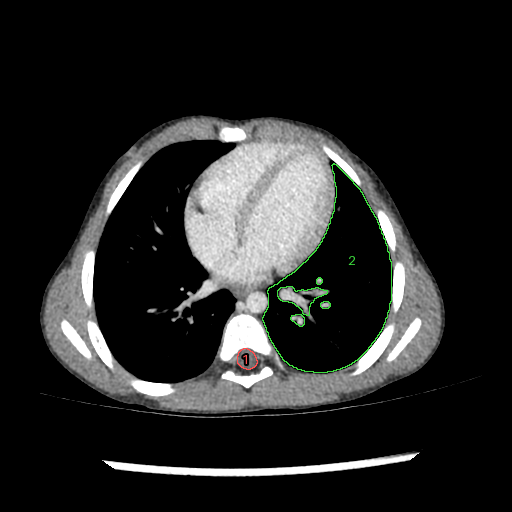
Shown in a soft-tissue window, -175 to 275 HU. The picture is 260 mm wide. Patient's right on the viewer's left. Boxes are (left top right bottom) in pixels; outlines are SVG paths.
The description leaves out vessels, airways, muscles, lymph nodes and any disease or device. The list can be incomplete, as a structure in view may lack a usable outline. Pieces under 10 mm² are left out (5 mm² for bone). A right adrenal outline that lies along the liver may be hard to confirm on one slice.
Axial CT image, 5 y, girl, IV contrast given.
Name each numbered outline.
1: spinal canal
2: left lung
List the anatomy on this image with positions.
- Right lung: outline M191 140H217L233 146L198 175L187 193L183 208L185 239L191 254L207 276L195 291L186 293L175 311L179 316L194 302L221 289L231 293L235 299L234 308L223 326L213 360L205 370L181 381H148L128 371L115 358L100 329L94 302L96 252L108 218L145 163L162 148Z
- Nipple region of the right breast: (125 147 135 156)
- Heart: outline M270 142L307 144L323 155L333 183L329 220L311 251L281 277L263 282L223 281L202 264L190 247L185 223L188 195L200 175L235 148Z
- Esophagus: (233 286 248 298)
- Spinal canal: (237 348 257 369)
- Left lung: outline M333 163L360 189L377 219L391 261V301L381 331L357 360L333 371H304L282 359L268 336L262 317L268 306V288L304 262L326 232L336 196Z with a hole M287 286L295 291L317 287L327 292L310 303L307 315L294 303L278 297L277 291Z with a hole M296 314L304 318L301 326L290 318Z
- Skeleton: outline M64 320L76 331L84 342L91 354L89 358L84 356L63 332L61 328V323Z; (81 251 93 305); outline M88 321L93 322L100 331L111 356V367H109L101 359L92 345L87 330Z; outline M138 163L140 164L136 172L116 203L108 212L107 206L114 190L126 174Z; (131 380 173 396); (220 127 245 141); (220 314 270 360); outline M265 367H268L271 370L272 374L253 383L249 387H245L240 383L224 379L222 377V374L228 371H231L235 375L239 376H249L252 374L255 375L258 374Z; outline M324 146L337 154L355 172L360 182L358 184L325 152Z; outline M390 325L393 326L392 336L379 357L362 372L353 374L358 368V362L360 359L373 345L382 332Z; (378 211 395 250); outline M416 318H418L421 322L419 329L395 358L389 361L387 359L388 355L401 339L410 324Z; (392 263 405 311)
- Outer skin contour: outline M188 116L229 119L277 117L311 124L336 137L371 169L397 208L437 284L443 304V330L439 343L420 368L370 394L342 403L245 414L180 415L111 399L82 382L56 359L42 332V301L96 191L111 167L140 138L162 124Z